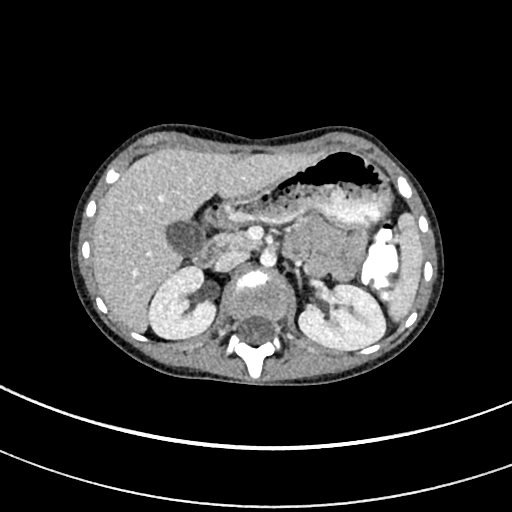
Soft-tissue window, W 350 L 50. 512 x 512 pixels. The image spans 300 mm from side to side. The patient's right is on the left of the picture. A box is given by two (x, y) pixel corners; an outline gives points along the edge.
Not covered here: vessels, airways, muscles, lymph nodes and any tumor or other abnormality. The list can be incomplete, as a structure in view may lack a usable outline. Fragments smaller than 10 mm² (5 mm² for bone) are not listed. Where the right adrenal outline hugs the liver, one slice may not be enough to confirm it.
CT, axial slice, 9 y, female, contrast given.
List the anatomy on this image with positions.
Spinal canal: (238, 315)-(273, 345). Liver: outline (168, 148) (226, 154) (319, 155) (256, 191) (229, 198) (215, 193) (190, 217) (168, 220) (162, 227) (163, 243) (182, 260) (150, 294) (145, 304) (147, 326) (137, 332) (112, 313) (100, 292) (92, 264) (92, 230) (102, 201) (119, 177) (140, 158); 55.5 cm². Gallbladder at (164, 219)-(205, 256); 4.3 cm². Spleen at outline (403, 212) (409, 213) (417, 226) (422, 250) (422, 263) (417, 291) (411, 307) (402, 320) (394, 323) (388, 315) (387, 306) (394, 295) (400, 272) (401, 248) (398, 217); 7.8 cm². The stomach is at outline (338, 148) (365, 154) (387, 176) (392, 204) (387, 216) (376, 224) (364, 228) (342, 228) (316, 210) (305, 211) (296, 219) (278, 225) (260, 222) (238, 225) (226, 215) (224, 200) (255, 194); 29.3 cm². The pancreas is at (215, 230)-(261, 250); 2.3 cm². Duodenum at outline (212, 236) (222, 248) (230, 251) (222, 251) (210, 265) (205, 268) (201, 268) (194, 264) (191, 259) (203, 249) (207, 240); (201, 202)-(237, 229); 4.1 cm². Small intestine at outline (310, 211) (318, 213) (326, 222) (341, 230) (371, 231) (364, 256) (350, 280) (333, 281) (308, 276) (299, 265) (282, 255) (281, 238) (284, 227); 14.8 cm². Large intestine: (359, 219)-(399, 305); 8.0 cm². Right kidney at outline (186, 266) (199, 268) (203, 282) (187, 296) (189, 306) (184, 313) (191, 312) (199, 302) (208, 300) (216, 308) (215, 316) (208, 327) (196, 335) (182, 339) (165, 338) (152, 329) (148, 318) (149, 308) (159, 286); 11.4 cm². Left kidney: outline (337, 284) (356, 286) (377, 302) (386, 326) (378, 340) (362, 348) (340, 350) (318, 343) (302, 332) (298, 318) (309, 304) (320, 309) (326, 320) (330, 319) (330, 292); 13.8 cm². Bones at (82, 242)-(89, 257); (86, 201)-(95, 216); (96, 298)-(106, 312); (106, 170)-(119, 182); (132, 333)-(145, 340); outline (232, 336) (235, 336) (238, 339) (239, 343) (243, 342) (252, 348) (258, 348) (267, 342) (269, 342) (274, 347) (273, 352) (270, 355) (266, 355) (264, 357) (262, 361) (261, 371) (257, 377) (251, 376) (248, 367) (241, 356) (238, 355) (233, 349) (231, 351) (228, 351) (228, 346); (238, 271)-(268, 287); (362, 345)-(379, 353); (398, 177)-(411, 197); (405, 313)-(416, 326); (419, 216)-(427, 231); (424, 262)-(432, 280). The skin surface is at outline (167, 123) (194, 124) (255, 138) (326, 126) (347, 126) (378, 139) (423, 189) (441, 236) (444, 266) (441, 292) (420, 333) (385, 363) (347, 379) (317, 385) (250, 385) (177, 377) (148, 367) (114, 344) (91, 319) (74, 285) (70, 264) (74, 213) (92, 176) (121, 144) (141, 130).